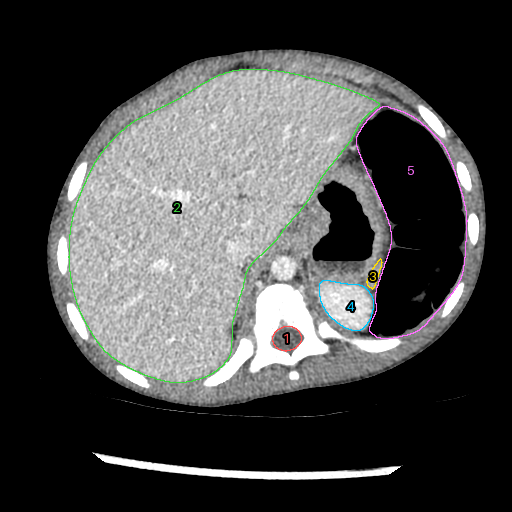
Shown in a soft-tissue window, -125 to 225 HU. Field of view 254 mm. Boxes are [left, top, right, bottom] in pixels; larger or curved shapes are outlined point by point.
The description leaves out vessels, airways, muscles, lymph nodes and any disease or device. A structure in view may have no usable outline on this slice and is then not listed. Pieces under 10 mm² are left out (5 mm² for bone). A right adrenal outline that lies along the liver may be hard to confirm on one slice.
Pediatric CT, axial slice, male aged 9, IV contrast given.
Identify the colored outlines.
1: spinal canal
2: liver
3: pancreas
4: left kidney
5: large intestine
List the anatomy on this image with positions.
| Organ or tissue | Where |
|---|---|
| Liver | outline 239,69 299,74 352,90 379,105 358,125 351,140 322,176 300,211 248,268 232,322 231,352 224,364 213,373 192,381 156,379 125,366 105,352 79,311 68,257 74,208 94,162 121,130 209,79 |
| Right adrenal gland | [237, 285, 247, 326] |
| Spinal canal | outline 283,326 292,326 296,328 301,335 300,343 295,348 286,351 275,347 272,341 272,336 274,332 |
| Stomach | outline 339,162 350,166 361,176 381,214 386,232 381,252 369,271 352,281 329,279 317,271 303,253 296,235 320,185 |
| Left adrenal gland | [307, 261, 317, 297] |
| Left kidney | outline 322,280 359,284 369,291 373,299 373,309 369,321 362,329 351,330 345,328 328,315 322,306 319,296 319,283 |
| Large intestine | outline 382,106 413,116 443,144 459,183 467,220 464,265 457,286 424,326 413,333 393,338 376,337 369,331 376,310 376,287 390,248 391,232 356,146 356,136 361,127 |
| Pancreas | [366, 258, 382, 289] |
| Bones | [57, 237, 68, 273]; [67, 303, 87, 338]; [68, 162, 86, 200]; [117, 365, 149, 387]; outline 242,338 248,339 252,343 253,352 251,355 225,381 214,386 205,385 204,382 224,366 235,353; outline 274,284 286,284 300,291 305,307 311,316 315,334 327,346 327,350 323,353 307,355 291,365 271,363 256,371 251,371 251,363 257,349 254,332 256,300 264,289 with a hole 289,325 297,328 304,336 303,341 291,355 270,345 274,331; [289, 371, 298, 379]; [318, 322, 341, 337]; outline 384,339 397,339 399,343 396,346 381,352 370,352 361,349 352,342 353,340; [418, 106, 445, 137]; [442, 283, 463, 316]; [456, 162, 471, 190]; [467, 213, 479, 243] |
| Skin surface | outline 260,49 315,51 375,68 410,88 450,127 471,155 483,192 484,241 475,284 460,313 436,340 407,360 370,377 228,407 193,407 145,397 117,384 92,365 60,317 52,296 47,260 48,234 56,202 82,148 116,107 190,62 |